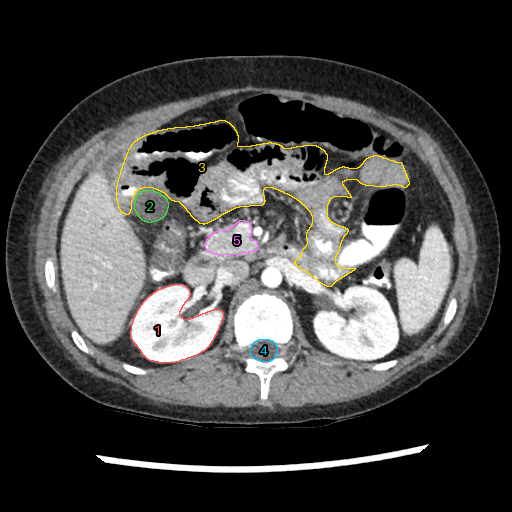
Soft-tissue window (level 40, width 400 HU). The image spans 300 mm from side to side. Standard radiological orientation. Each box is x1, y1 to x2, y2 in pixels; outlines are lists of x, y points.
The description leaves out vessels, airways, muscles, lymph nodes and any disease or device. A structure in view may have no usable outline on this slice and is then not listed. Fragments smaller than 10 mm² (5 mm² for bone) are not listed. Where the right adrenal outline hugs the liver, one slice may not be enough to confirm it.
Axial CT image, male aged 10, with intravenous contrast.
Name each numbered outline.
1: right kidney
2: gallbladder
3: small intestine
4: spinal canal
5: pancreas
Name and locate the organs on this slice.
[{"structure": "spinal canal", "location": ["outline [258, 339, 269, 339, 276, 344, 277, 353, 272, 360, 260, 361, 251, 356, 250, 347, 253, 342]"]},
{"structure": "liver", "location": ["outline [96, 170, 105, 177, 113, 207, 139, 240, 145, 268, 143, 285, 123, 331, 106, 345, 93, 343, 74, 321, 66, 300, 60, 261, 61, 232, 66, 214, 87, 175]"], "area": "35.2 cm²"},
{"structure": "gallbladder", "location": ["outline [143, 190, 153, 190, 160, 193, 167, 199, 167, 211, 162, 218, 155, 221, 147, 222, 142, 220, 137, 215, 134, 209, 134, 203, 137, 194]"], "area": "3.1 cm²"},
{"structure": "spleen", "location": ["outline [431, 223, 438, 226, 449, 248, 451, 258, 449, 282, 430, 322, 418, 333, 408, 335, 400, 322, 394, 265, 401, 258, 408, 258, 417, 266, 419, 264, 424, 234]"], "area": "14.2 cm²"},
{"structure": "pancreas", "location": ["outline [239, 220, 244, 220, 250, 223, 250, 237, 257, 242, 258, 246, 256, 250, 240, 254, 215, 254, 205, 248, 205, 241, 212, 233, 218, 230, 228, 230]"], "area": "4.5 cm²"},
{"structure": "duodenum", "location": ["outline [201, 250, 213, 255, 217, 260, 214, 278, 209, 283, 200, 285, 190, 285, 184, 280, 182, 271, 186, 261]", "outline [277, 238, 295, 242, 299, 247, 298, 255, 293, 259, 277, 254, 269, 255, 252, 261, 246, 261, 244, 259, 244, 256, 247, 254, 259, 250, 267, 242]"], "area": "6.0 cm²"},
{"structure": "small intestine", "location": ["outline [218, 120, 225, 120, 234, 127, 238, 146, 271, 142, 284, 148, 320, 147, 327, 154, 325, 174, 342, 166, 356, 168, 373, 155, 402, 163, 409, 181, 406, 187, 397, 184, 365, 185, 356, 179, 347, 179, 342, 183, 351, 197, 334, 196, 327, 205, 328, 218, 348, 229, 335, 262, 341, 268, 354, 270, 326, 286, 294, 263, 307, 243, 306, 232, 312, 216, 298, 200, 272, 187, 263, 190, 265, 201, 262, 205, 236, 207, 204, 224, 195, 220, 178, 201, 152, 187, 143, 187, 135, 192, 128, 214, 120, 211, 116, 185, 128, 149, 135, 140, 157, 130]"], "area": "64.2 cm²"},
{"structure": "large intestine", "location": ["outline [168, 218, 179, 220, 185, 225, 187, 230, 185, 258, 181, 271, 176, 277, 155, 284, 151, 283, 147, 276, 147, 259, 158, 230]", "outline [261, 92, 302, 100, 362, 120, 378, 134, 404, 144, 409, 152, 399, 160, 376, 153, 351, 157, 316, 143, 284, 146, 276, 141, 251, 139, 243, 129, 236, 104, 246, 96]", "outline [386, 187, 399, 187, 406, 192, 408, 204, 403, 222, 386, 247, 374, 257, 356, 266, 340, 265, 337, 258, 344, 246, 350, 240, 363, 235, 360, 230, 360, 216, 369, 194, 376, 188]", "outline [385, 258, 391, 262, 391, 270, 389, 273, 391, 287, 388, 290, 383, 290, 363, 284, 361, 281, 369, 274, 373, 267, 380, 260]"], "area": "42.0 cm²"},
{"structure": "right kidney", "location": ["outline [174, 284, 183, 284, 190, 292, 179, 312, 182, 318, 189, 319, 213, 309, 221, 310, 223, 318, 213, 340, 200, 353, 175, 362, 149, 360, 130, 338, 132, 320, 149, 295]"], "area": "16.6 cm²"},
{"structure": "left kidney", "location": ["outline [351, 286, 366, 286, 377, 290, 386, 298, 393, 311, 398, 327, 398, 341, 383, 357, 355, 360, 336, 355, 321, 344, 314, 332, 312, 320, 323, 308, 332, 309, 349, 321, 356, 316, 343, 298, 344, 290]"], "area": "15.7 cm²"},
{"structure": "bones", "location": ["x1=45 y1=261 x2=54 y2=287", "x1=72 y1=332 x2=88 y2=351", "x1=124 y1=364 x2=145 y2=373", "outline [263, 294, 278, 298, 287, 306, 292, 324, 291, 335, 283, 343, 262, 338, 240, 346, 236, 338, 234, 317, 238, 308, 247, 299, 251, 296]", "outline [276, 358, 281, 358, 287, 364, 287, 367, 284, 370, 278, 370, 272, 374, 269, 381, 267, 396, 264, 399, 261, 397, 261, 385, 259, 376, 254, 372, 249, 372, 246, 370, 247, 360, 255, 359, 260, 362, 267, 363]", "x1=374 y1=361 x2=395 y2=370", "x1=444 y1=300 x2=455 y2=323"]},
{"structure": "skin surface", "location": ["outline [270, 54, 334, 60, 387, 76, 421, 96, 452, 128, 485, 180, 499, 230, 497, 283, 481, 330, 461, 356, 432, 378, 386, 405, 348, 419, 246, 427, 217, 423, 185, 424, 124, 413, 93, 401, 72, 387, 43, 359, 23, 330, 12, 304, 4, 248, 12, 202, 26, 169, 56, 125, 84, 98, 114, 80, 177, 60]"]}]